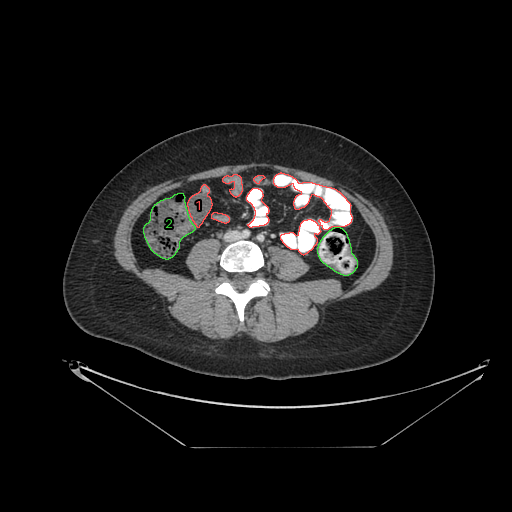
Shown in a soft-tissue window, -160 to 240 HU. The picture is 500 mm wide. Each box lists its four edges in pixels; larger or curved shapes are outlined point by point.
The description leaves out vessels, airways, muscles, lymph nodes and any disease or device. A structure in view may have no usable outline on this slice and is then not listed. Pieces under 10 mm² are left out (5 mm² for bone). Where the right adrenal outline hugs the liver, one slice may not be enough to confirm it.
Transverse CT slice, girl, 16 years old, IV and oral contrast given.
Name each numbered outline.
1: small intestine
2: large intestine
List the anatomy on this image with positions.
The large intestine is at left=143, top=193, right=195, bottom=259; left=317, top=227, right=357, bottom=275. Small intestine at left=187, top=184, right=212, bottom=227; left=211, top=212, right=229, bottom=223; outline (233, 174) (237, 174) (241, 177) (242, 184) (242, 191) (236, 197) (233, 196) (229, 191) (229, 189) (232, 189) (234, 187) (234, 182) (232, 181) (229, 183) (225, 183) (222, 181) (222, 178) (224, 176) (231, 176); left=246, top=188, right=269, bottom=227; left=253, top=175, right=265, bottom=183; outline (280, 172) (292, 176) (299, 183) (312, 182) (339, 191) (351, 205) (351, 222) (345, 226) (332, 226) (328, 229) (323, 229) (320, 225) (321, 231) (318, 234) (314, 234) (317, 238) (316, 244) (303, 255) (297, 249) (287, 247) (280, 239) (281, 234) (293, 232) (297, 235) (300, 223) (303, 220) (311, 219) (318, 225) (320, 224) (319, 219) (326, 222) (329, 220) (331, 210) (320, 197) (313, 194) (304, 207) (295, 209) (293, 205) (294, 198) (301, 192) (295, 189) (292, 183) (285, 187) (274, 185) (273, 178). The bones are at outline (259, 279) (265, 282) (268, 285) (269, 289) (265, 295) (254, 296) (246, 303) (243, 309) (243, 320) (241, 321) (234, 302) (227, 295) (219, 294) (215, 290) (224, 282) (227, 282) (237, 293) (245, 293) (249, 289) (250, 285); left=220, top=240, right=263, bottom=271. Skin surface at outline (226, 122) (295, 122) (329, 130) (367, 150) (399, 181) (429, 237) (435, 280) (427, 319) (415, 340) (398, 356) (371, 367) (315, 377) (216, 377) (183, 369) (132, 347) (96, 337) (73, 321) (64, 302) (64, 269) (80, 223) (100, 191) (129, 162) (155, 144) (187, 130).